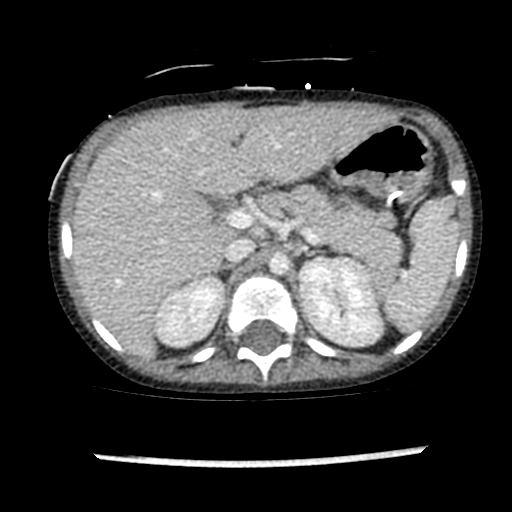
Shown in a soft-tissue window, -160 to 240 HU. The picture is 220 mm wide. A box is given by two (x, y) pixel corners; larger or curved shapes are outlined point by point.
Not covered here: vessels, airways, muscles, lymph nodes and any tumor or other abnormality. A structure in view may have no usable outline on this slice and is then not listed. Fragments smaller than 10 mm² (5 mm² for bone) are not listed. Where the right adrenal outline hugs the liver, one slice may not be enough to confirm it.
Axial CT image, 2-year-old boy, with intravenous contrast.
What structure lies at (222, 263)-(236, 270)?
Right adrenal gland.
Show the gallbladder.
Outline (199, 191) (219, 197) (234, 196) (237, 199) (238, 205) (227, 216) (221, 217) (217, 215) (215, 211) (203, 200) (198, 192).
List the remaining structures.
Spinal canal: outline (257, 320) (268, 320) (273, 323) (279, 330) (280, 341) (273, 349) (265, 351) (256, 351) (251, 349) (246, 344) (246, 330)
Liver: outline (202, 109) (359, 110) (389, 114) (397, 119) (365, 133) (301, 179) (274, 185) (260, 180) (228, 195) (197, 188) (197, 195) (215, 215) (212, 222) (239, 233) (224, 252) (216, 271) (183, 281) (160, 298) (151, 319) (157, 354) (154, 358) (142, 357) (128, 351) (101, 323) (90, 306) (74, 260) (74, 209) (91, 167) (122, 131) (155, 116)
Spleen: outline (450, 194) (456, 201) (456, 209) (451, 217) (457, 220) (459, 233) (449, 275) (429, 316) (417, 328) (403, 332) (384, 318) (383, 305) (392, 286) (408, 273) (410, 251) (414, 246) (409, 235) (410, 224) (424, 202)
Stomach: outline (395, 121) (419, 131) (431, 147) (431, 179) (415, 201) (387, 201) (376, 197) (362, 185) (345, 185) (332, 178) (329, 165) (335, 156) (368, 133)
Pancreas: outline (304, 184) (327, 194) (329, 204) (334, 209) (360, 205) (375, 213) (388, 212) (394, 216) (397, 224) (391, 230) (400, 240) (401, 258) (397, 273) (381, 301) (376, 295) (373, 275) (364, 262) (346, 251) (332, 251) (328, 244) (322, 244) (320, 235) (302, 215) (290, 215) (285, 211) (285, 217) (275, 217) (264, 212) (258, 203) (258, 197) (263, 192) (271, 189) (291, 192)
Small intestine: (330, 192)-(353, 207)
Left adrenal gland: (305, 249)-(324, 255)
Right kidney: outline (206, 275) (218, 277) (225, 289) (225, 303) (212, 330) (204, 338) (185, 348) (170, 348) (163, 345) (152, 328) (153, 317) (159, 302) (176, 286)
Left kidney: outline (322, 254) (349, 256) (366, 268) (385, 328) (374, 344) (365, 348) (332, 344) (316, 333) (302, 316) (296, 291) (297, 273) (303, 261)
Skeleton: (62, 224)-(72, 257); outline (94, 320) (98, 321) (113, 336) (121, 349) (118, 350) (112, 347) (99, 334) (94, 325); (194, 348)-(213, 361); outline (251, 278) (273, 280) (287, 292) (291, 307) (296, 315) (294, 330) (291, 333) (266, 317) (253, 319) (238, 332) (235, 332) (230, 327) (229, 315) (232, 310) (234, 294) (241, 284); outline (285, 344) (288, 344) (290, 346) (289, 355) (286, 357) (277, 357) (268, 368) (265, 378) (260, 368) (251, 359) (245, 357) (238, 357) (238, 352) (243, 347) (251, 350) (260, 356) (266, 356) (277, 347); (308, 339)-(334, 355); (394, 331)-(421, 353); (452, 180)-(465, 194); (456, 241)-(466, 275)
Outer skin contour: outline (247, 85) (349, 89) (402, 98) (440, 114) (461, 138) (473, 163) (482, 201) (482, 238) (477, 272) (468, 299) (448, 331) (427, 353) (397, 373) (356, 387) (301, 393) (217, 395) (158, 390) (134, 383) (110, 368) (85, 343) (66, 316) (52, 280) (47, 237) (50, 191) (66, 157) (102, 120) (141, 100) (172, 93)